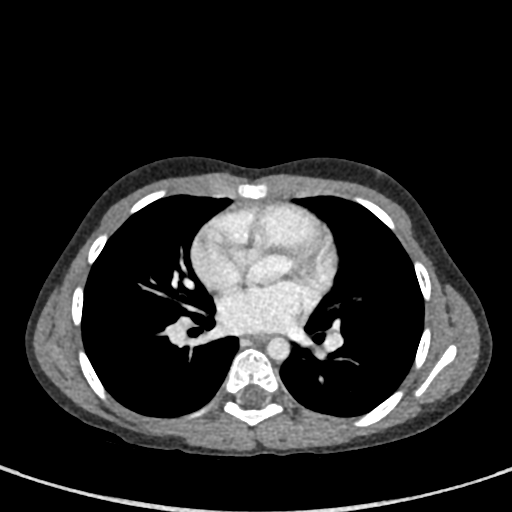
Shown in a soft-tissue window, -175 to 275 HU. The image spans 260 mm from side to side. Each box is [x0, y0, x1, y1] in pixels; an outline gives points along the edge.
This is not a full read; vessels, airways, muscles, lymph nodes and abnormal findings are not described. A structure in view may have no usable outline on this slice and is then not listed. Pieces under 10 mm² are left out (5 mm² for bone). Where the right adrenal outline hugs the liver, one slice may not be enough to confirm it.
Pediatric CT, axial slice, 6-year-old female, contrast given.
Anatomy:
The right lung is at outline 179,195 227,200 225,206 197,230 188,254 195,276 213,303 213,325 192,335 190,331 198,324 190,315 183,314 159,334 166,336 174,347 187,347 190,355 197,346 227,337 237,339 237,349 223,380 207,402 187,413 162,417 134,411 106,389 84,347 82,310 88,276 111,236 132,215 149,204 with a hole 181,255 196,285 193,290 182,285 175,290 170,284 173,270 179,268 with a hole 182,303 199,307 209,314 203,316 188,312. Right nipple region at [123, 168, 142, 180]. Heart: outline 270,203 295,204 327,227 337,255 335,274 328,290 300,327 286,333 239,335 216,321 214,298 192,265 191,247 199,231 211,219. Thymus at [227, 199, 254, 210]. The spinal canal is at [239, 384, 267, 409]. Esophagus: [250, 335, 272, 345]. Left lung at outline 319,196 357,204 387,227 413,267 423,301 423,325 407,372 382,401 356,415 336,415 307,407 290,392 280,374 295,350 306,350 320,362 360,365 350,356 331,356 345,341 339,315 324,329 307,329 308,321 320,307 326,313 361,302 365,297 358,294 352,295 347,302 327,302 342,285 346,267 332,228 315,207 305,202. Left nipple region: [372, 169, 388, 182]. Bones: [71, 288, 82, 324]; outline 81,352 87,358 102,386 104,395 102,398 94,391 82,371 79,359; [88, 236, 106, 262]; outline 160,191 164,192 162,196 158,197 133,212 131,211 133,206 142,198 149,194; outline 228,402 236,404 242,410 261,410 269,404 278,405 282,408 282,410 251,425 227,412 224,409 224,407; [226, 349, 277, 393]; [238, 185, 265, 198]; outline 356,198 367,200 384,211 391,219 393,227 392,228 387,225 372,211 357,201; outline 397,392 401,392 401,397 394,407 383,417 368,425 356,425 357,422; [415, 263, 430, 299]; outline 451,345 455,346 456,348 456,353 453,359 434,376 424,391 417,396 415,393 416,391 426,380 445,351; [416, 329, 430, 367]. Skin surface: outline 181,156 207,157 249,167 306,158 339,158 366,164 397,181 426,215 485,313 491,336 491,355 474,391 451,414 420,433 390,444 337,455 213,459 174,451 139,449 63,409 37,380 26,353 26,329 38,294 90,208 113,183 151,162.